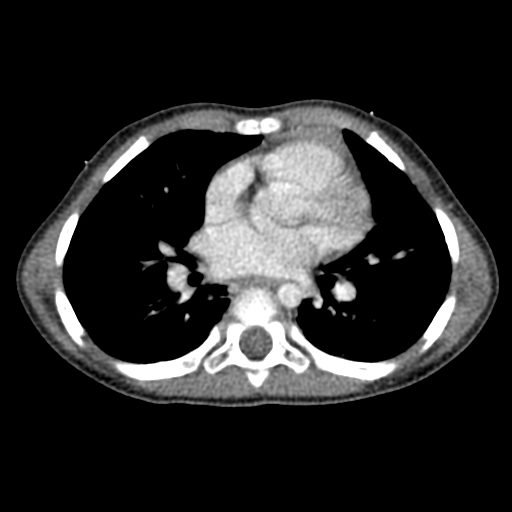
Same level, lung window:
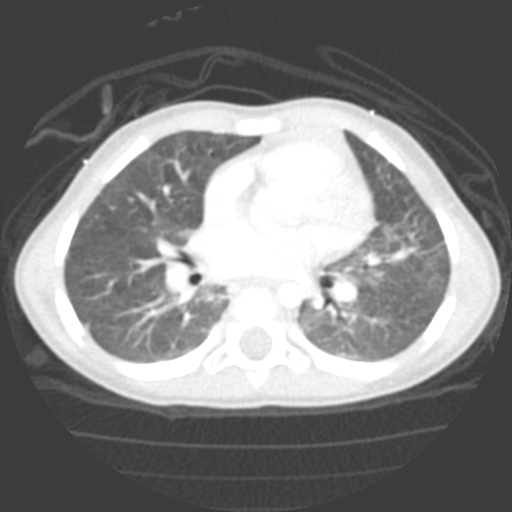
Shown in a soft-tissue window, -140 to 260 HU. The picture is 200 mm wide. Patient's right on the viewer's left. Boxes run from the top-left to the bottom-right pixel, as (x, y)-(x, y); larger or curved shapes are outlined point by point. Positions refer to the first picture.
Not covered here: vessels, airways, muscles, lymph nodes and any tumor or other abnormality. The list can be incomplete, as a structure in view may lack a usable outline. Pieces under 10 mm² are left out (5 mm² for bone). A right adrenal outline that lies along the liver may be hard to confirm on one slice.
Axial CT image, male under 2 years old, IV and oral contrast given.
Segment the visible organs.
| Structure | Location |
|---|---|
| Spinal canal | (239, 325)-(272, 358) |
| Right lung | outline (183, 130) (260, 138) (256, 145) (214, 171) (203, 195) (203, 219) (197, 228) (186, 233) (184, 244) (177, 247) (162, 239) (157, 242) (166, 265) (165, 284) (174, 304) (185, 304) (198, 289) (188, 281) (195, 272) (201, 275) (199, 285) (202, 288) (222, 287) (222, 297) (228, 302) (219, 319) (196, 347) (170, 359) (128, 361) (101, 348) (78, 318) (64, 285) (64, 262) (80, 218) (102, 188) (154, 142) |
| Left lung | outline (347, 131) (405, 175) (435, 216) (449, 256) (447, 289) (425, 329) (402, 351) (373, 361) (330, 353) (318, 347) (306, 336) (298, 321) (299, 308) (305, 300) (316, 310) (325, 309) (334, 318) (345, 318) (350, 314) (345, 308) (356, 299) (356, 281) (348, 274) (348, 268) (339, 270) (331, 265) (354, 250) (377, 224) (372, 196) (344, 137) with a hole (369, 253) (379, 255) (382, 260) (370, 266) (364, 259) |
| Heart | outline (293, 139) (314, 140) (343, 158) (367, 196) (369, 221) (365, 231) (339, 254) (285, 277) (251, 273) (232, 277) (214, 275) (200, 256) (195, 242) (205, 221) (209, 183) (228, 166) |
| Esophagus | (239, 275)-(268, 286) |
| Bones | (55, 214)-(77, 264); outline (58, 291) (60, 291) (67, 299) (82, 328) (82, 333) (79, 336) (82, 342) (81, 344) (79, 344) (73, 339) (62, 321) (56, 304) (56, 293); outline (142, 136) (148, 143) (147, 146) (131, 158) (113, 176) (105, 181) (104, 176) (106, 172); outline (215, 327) (218, 329) (219, 339) (202, 356) (196, 368) (192, 371) (169, 378) (140, 380) (124, 373) (117, 367) (117, 364) (145, 365) (181, 358) (197, 349) (209, 337); outline (252, 290) (262, 290) (268, 296) (275, 310) (270, 320) (282, 325) (285, 340) (308, 360) (306, 368) (301, 372) (296, 372) (284, 363) (268, 367) (267, 375) (258, 386) (255, 386) (247, 375) (248, 372) (256, 374) (257, 369) (228, 364) (210, 373) (204, 365) (205, 361) (226, 342) (228, 326) (241, 322) (235, 313) (236, 306) (246, 293) with a hole (256, 324) (263, 326) (269, 332) (273, 343) (272, 349) (262, 361) (251, 362) (240, 351) (238, 340) (245, 328); (237, 118)-(279, 133); outline (292, 326) (295, 326) (300, 334) (313, 347) (325, 354) (354, 362) (392, 363) (394, 364) (394, 367) (385, 375) (371, 380) (363, 380) (355, 377) (340, 375) (322, 369) (317, 365) (307, 348) (291, 336) (290, 333); outline (372, 132) (375, 132) (398, 156) (403, 164) (403, 169) (389, 160) (383, 153) (367, 141); outline (452, 296) (455, 300) (454, 306) (444, 328) (438, 337) (428, 347) (423, 349) (427, 341) (424, 337) (424, 334) (438, 310) (445, 301); (436, 209)-(459, 261) |
| Skin surface | outline (308, 99) (345, 103) (402, 130) (431, 160) (485, 237) (497, 269) (497, 294) (485, 324) (457, 356) (411, 385) (364, 399) (326, 405) (218, 407) (154, 403) (124, 395) (79, 371) (46, 342) (20, 299) (18, 263) (33, 233) (107, 140) (131, 123) (175, 106) (193, 103) (264, 106) |